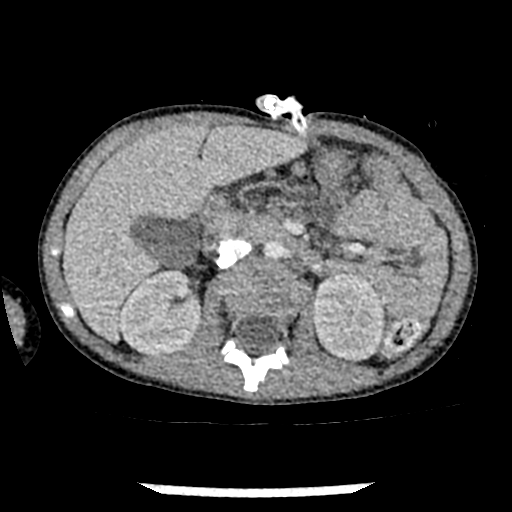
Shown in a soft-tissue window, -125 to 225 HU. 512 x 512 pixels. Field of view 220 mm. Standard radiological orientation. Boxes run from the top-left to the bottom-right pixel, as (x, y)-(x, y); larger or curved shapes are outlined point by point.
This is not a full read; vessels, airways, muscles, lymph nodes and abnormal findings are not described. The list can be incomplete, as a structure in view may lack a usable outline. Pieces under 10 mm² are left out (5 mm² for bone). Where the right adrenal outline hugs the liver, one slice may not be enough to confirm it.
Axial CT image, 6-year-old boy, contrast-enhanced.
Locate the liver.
Outline (190, 126) (264, 128) (291, 135) (301, 140) (305, 148) (290, 159) (231, 183) (214, 186) (189, 215) (134, 214) (125, 226) (125, 236) (157, 267) (125, 297) (117, 317) (118, 340) (110, 341) (86, 322) (68, 289) (63, 267) (68, 222) (94, 176) (117, 152) (151, 134).
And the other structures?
Vertebral canal: (237, 315)-(278, 354)
Gallbladder: outline (139, 214) (166, 215) (191, 225) (199, 238) (199, 246) (194, 260) (185, 267) (174, 268) (137, 249) (128, 238) (126, 229) (129, 221)
Stomach: (313, 146)-(350, 194)
Duodenum: outline (224, 212) (236, 212) (252, 216) (278, 226) (314, 250) (319, 256) (319, 261) (315, 265) (308, 265) (278, 241) (264, 243) (254, 243) (245, 239) (210, 241) (204, 235) (204, 231) (213, 219)
Small bowel: outline (362, 189) (395, 192) (421, 201) (443, 230) (448, 270) (432, 316) (389, 316) (380, 293) (367, 280) (349, 273) (324, 272) (328, 260) (334, 257) (392, 266) (397, 270) (420, 265) (421, 255) (417, 251) (327, 231) (315, 220) (308, 207) (308, 203) (317, 198) (329, 198) (348, 205)
Large bowel: outline (214, 191) (221, 191) (227, 193) (231, 199) (230, 206) (228, 209) (221, 211) (207, 223) (201, 225) (195, 222) (192, 219) (192, 216) (207, 196); outline (370, 150) (374, 150) (384, 155) (398, 167) (402, 179) (410, 186) (412, 190) (411, 195) (407, 195) (392, 189) (378, 187) (372, 184) (366, 178) (363, 169) (363, 157) (364, 154); (378, 316)-(430, 359)
Right kidney: outline (167, 270) (180, 272) (186, 277) (187, 283) (176, 291) (173, 300) (177, 304) (192, 294) (196, 295) (200, 304) (199, 321) (191, 339) (183, 347) (166, 354) (142, 353) (132, 347) (122, 333) (122, 310) (139, 285) (155, 274)
Left kidney: outline (335, 275) (351, 276) (366, 282) (380, 300) (383, 310) (381, 340) (377, 349) (364, 359) (348, 360) (334, 355) (325, 349) (316, 333) (316, 294) (321, 283)
Bone: (62, 305)-(72, 315); outline (229, 341) (232, 341) (235, 345) (235, 348) (243, 352) (250, 359) (252, 366) (255, 364) (255, 361) (257, 359) (263, 356) (274, 354) (279, 347) (283, 348) (288, 361) (287, 363) (283, 363) (280, 368) (269, 368) (263, 380) (260, 380) (257, 383) (257, 389) (254, 391) (248, 391) (244, 389) (245, 379) (240, 367) (234, 363) (225, 361) (224, 359) (225, 354) (222, 352) (222, 350)
Body surface (skin): outline (175, 104) (237, 106) (263, 116) (287, 118) (298, 129) (314, 114) (349, 114) (376, 122) (422, 150) (431, 159) (435, 176) (462, 204) (477, 251) (477, 278) (471, 304) (449, 348) (421, 374) (371, 395) (298, 405) (247, 405) (176, 393) (130, 381) (97, 365) (53, 330) (46, 331) (32, 347) (23, 347) (17, 341) (1, 305) (4, 294) (1, 290) (12, 288) (29, 292) (36, 286) (40, 229) (60, 181) (72, 163) (107, 128) (142, 110)